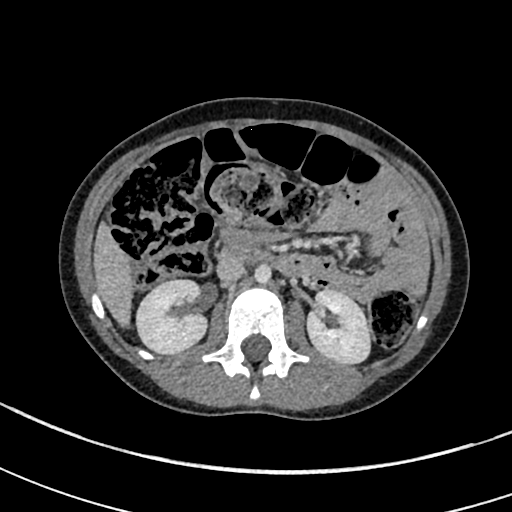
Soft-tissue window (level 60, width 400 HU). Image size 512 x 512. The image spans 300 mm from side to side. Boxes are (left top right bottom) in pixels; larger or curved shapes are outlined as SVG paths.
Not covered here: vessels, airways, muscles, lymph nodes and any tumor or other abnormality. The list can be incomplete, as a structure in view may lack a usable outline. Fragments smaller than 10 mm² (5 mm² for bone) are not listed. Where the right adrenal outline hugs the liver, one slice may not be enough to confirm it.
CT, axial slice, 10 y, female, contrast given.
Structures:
The spinal canal is at (240 334 270 361). The liver is at outline M101 221H103L109 235L125 256L129 265L131 305L130 324L127 328L121 326L106 307L94 274V242Z. Duodenum: (218 246 277 264). Small intestine: (219 225 295 246); outline M384 168L406 189L427 232L430 269L420 302L404 287L388 285L372 293L361 305L337 289H317L306 279L285 275L273 267L282 253H306L332 256L343 272L353 276L364 277L376 270L382 258L368 252L363 233H306L305 230L324 207L330 189L345 184H368Z. Large intestine: outline M255 122H290L323 131L365 152L378 162L380 169L366 183H343L320 190L313 215L298 230L254 229L218 222L209 244L212 264L209 275L203 278H166L136 298L130 262L104 221L105 209L119 184L139 163L167 144L210 128Z; (367 287 419 349). The right kidney is at outline M177 278L193 280L198 285L200 293L196 301L182 304L174 314L182 316L196 312L207 318L208 325L204 336L194 345L175 354L163 355L150 350L141 342L136 330L135 313L143 297L152 288Z. Left kidney at outline M322 290H332L346 295L363 311L369 333L370 352L362 362L357 364L335 363L323 356L311 342L306 325L310 310L314 311L329 328L335 329L340 326L334 314L315 300V295Z. Bones at (92 295 103 317); (139 350 152 358); outline M254 288L267 290L277 297L282 308L283 333L287 346L296 354L308 358L305 362H292L283 377H279L276 373L264 375L263 369L271 363L268 354L272 345L259 331L250 333L240 343L244 357L241 364L247 368L248 376L243 373L230 376L219 361L202 359L203 356L214 353L225 345L232 304L241 293Z; (250 387 259 398); (418 316 426 328). Skin surface at outline M243 96L312 100L349 110L372 121L405 143L432 169L453 201L463 225L469 255V281L465 303L451 335L437 354L398 391L367 409L338 420L308 422L262 413L209 418L166 409L132 389L97 355L73 322L62 295L58 269L62 223L73 195L92 168L124 139L168 114L200 102Z.